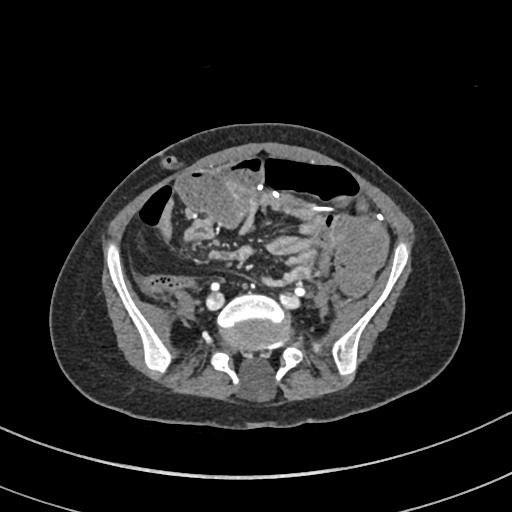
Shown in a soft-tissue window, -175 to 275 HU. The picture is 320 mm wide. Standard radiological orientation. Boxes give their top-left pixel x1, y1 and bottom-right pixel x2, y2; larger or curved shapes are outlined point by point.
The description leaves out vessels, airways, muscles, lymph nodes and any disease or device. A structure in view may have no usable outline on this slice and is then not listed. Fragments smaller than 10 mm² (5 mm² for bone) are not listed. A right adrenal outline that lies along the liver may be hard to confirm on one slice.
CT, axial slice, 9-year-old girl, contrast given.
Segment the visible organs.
[{"structure": "small intestine", "location": ["outline [204, 217, 207, 217, 212, 220, 212, 231, 214, 236, 212, 238, 205, 238, 194, 241, 184, 240, 182, 236, 183, 232, 195, 221]", "x1=185 y1=209 x2=193 y2=219", "outline [246, 244, 251, 246, 254, 250, 243, 261, 238, 261, 235, 259, 216, 260, 212, 259, 208, 255, 208, 252, 210, 251, 235, 251]", "outline [268, 193, 289, 194, 323, 208, 324, 218, 312, 240, 318, 252, 316, 266, 319, 277, 315, 281, 302, 280, 283, 286, 267, 286, 261, 281, 262, 275, 280, 279, 289, 268, 286, 265, 287, 259, 271, 254, 265, 248, 266, 245, 279, 236, 296, 236, 301, 224, 300, 220, 293, 215, 271, 210, 257, 211, 254, 215, 256, 226, 248, 233, 239, 235, 258, 197]"], "area": "19.5 cm²"},
{"structure": "large intestine", "location": ["x1=135 y1=230 x2=147 y2=253", "outline [253, 156, 338, 165, 361, 184, 381, 212, 389, 235, 385, 264, 364, 295, 345, 296, 336, 281, 325, 277, 320, 270, 321, 252, 315, 240, 328, 214, 335, 208, 315, 197, 277, 190, 264, 191, 255, 197, 243, 222, 233, 229, 219, 224, 209, 214, 191, 209, 174, 191, 170, 213, 171, 236, 167, 243, 157, 227, 140, 221, 138, 211, 141, 206, 176, 176]", "outline [151, 275, 186, 276, 192, 279, 197, 284, 197, 287, 177, 289, 169, 293, 159, 293, 151, 290, 144, 283, 143, 279]"], "area": "60.5 cm²"},
{"structure": "bones", "location": ["outline [112, 245, 117, 251, 123, 282, 129, 296, 170, 356, 169, 362, 162, 372, 156, 369, 151, 369, 147, 365, 140, 332, 112, 280, 107, 261, 108, 250]", "outline [217, 353, 223, 353, 227, 355, 227, 365, 233, 371, 238, 379, 236, 383, 227, 372, 216, 369, 213, 365, 212, 359, 214, 355]", "outline [247, 295, 265, 296, 273, 300, 282, 310, 284, 316, 283, 318, 279, 322, 274, 322, 266, 317, 254, 317, 236, 321, 232, 326, 229, 327, 221, 326, 218, 323, 218, 317, 220, 313, 234, 299]", "x1=268 y1=342 x2=281 y2=348", "outline [288, 347, 294, 347, 298, 349, 303, 356, 303, 360, 299, 361, 294, 366, 288, 369, 279, 379, 277, 379, 276, 374, 280, 368, 286, 365, 283, 353]", "outline [401, 244, 405, 246, 407, 252, 405, 264, 386, 297, 369, 318, 359, 335, 354, 369, 350, 373, 342, 374, 334, 358, 334, 345, 359, 321, 383, 293, 392, 271, 396, 249]"]},
{"structure": "skin surface", "location": ["outline [260, 122, 304, 126, 340, 140, 399, 183, 428, 212, 449, 248, 463, 288, 465, 317, 455, 353, 443, 369, 417, 391, 377, 409, 327, 423, 265, 429, 220, 429, 145, 421, 97, 405, 78, 391, 64, 374, 50, 338, 52, 293, 70, 250, 103, 202, 144, 161, 204, 130]"]}]